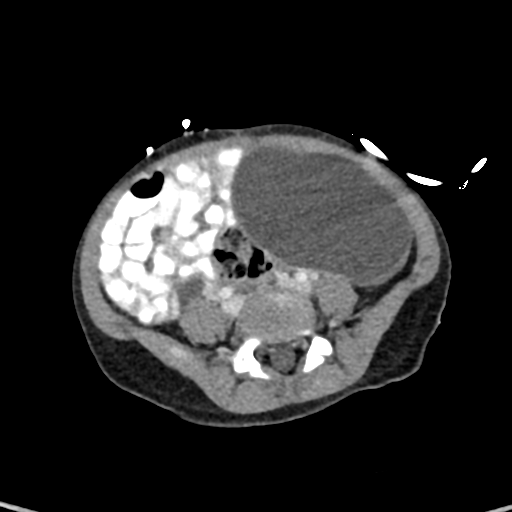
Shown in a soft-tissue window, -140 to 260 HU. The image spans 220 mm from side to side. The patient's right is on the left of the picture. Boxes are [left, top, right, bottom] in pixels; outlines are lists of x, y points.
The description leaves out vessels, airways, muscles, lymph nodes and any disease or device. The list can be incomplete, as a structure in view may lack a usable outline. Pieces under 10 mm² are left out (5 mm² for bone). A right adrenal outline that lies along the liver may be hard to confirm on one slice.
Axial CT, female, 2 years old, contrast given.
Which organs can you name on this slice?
Small intestine, large intestine and urinary bladder.
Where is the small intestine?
Outline 233,144 242,147 229,187 235,221 220,225 213,234 209,249 212,277 195,277 179,286 179,313 173,321 162,325 139,321 113,303 102,286 98,247 108,217 126,187 142,173.
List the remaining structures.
- Large intestine: outline 230,226 237,227 272,258 275,263 273,272 263,279 244,284 224,282 217,277 212,261 215,238 221,228; outline 397,271 399,271 388,281 378,285 358,286 354,284 356,282 372,282 380,280 394,274
- Urinary bladder: outline 258,145 332,151 356,160 373,172 398,197 415,227 411,245 401,264 381,277 360,280 292,265 271,254 240,226 232,200 234,175 244,150
- Bones: outline 250,338 256,338 259,340 259,343 253,349 252,354 259,363 260,369 268,376 267,378 255,377 247,371 238,372 234,369 233,358 244,343; outline 316,336 325,339 329,343 331,347 331,352 328,355 324,355 323,361 313,369 309,371 304,371 303,369 306,362 306,355 312,340
- Skin surface: outline 267,123 306,125 365,146 411,182 435,215 447,242 450,256 447,297 423,359 406,377 282,423 250,427 200,425 122,389 100,368 74,306 74,255 84,226 99,200 150,150 189,128 234,128